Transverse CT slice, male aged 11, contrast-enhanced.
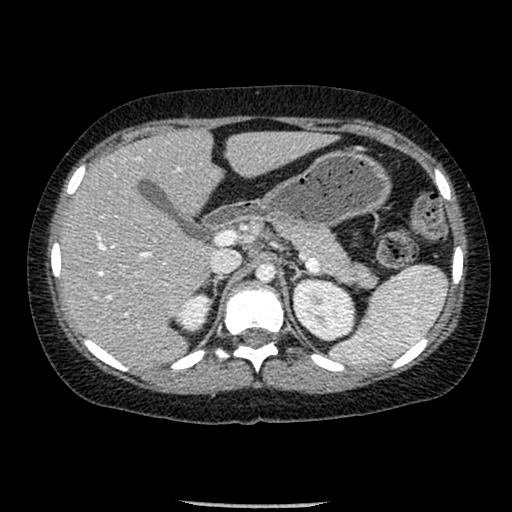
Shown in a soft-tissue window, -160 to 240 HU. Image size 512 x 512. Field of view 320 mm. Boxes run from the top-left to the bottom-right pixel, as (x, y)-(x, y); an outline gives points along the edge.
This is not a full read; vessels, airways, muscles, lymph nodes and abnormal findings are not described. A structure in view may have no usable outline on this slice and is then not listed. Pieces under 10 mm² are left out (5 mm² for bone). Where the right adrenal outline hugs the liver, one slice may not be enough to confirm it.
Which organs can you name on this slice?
Vertebral canal, liver, gallbladder, spleen, stomach, pancreas, duodenum, large bowel, right adrenal, left adrenal, right kidney and left kidney.
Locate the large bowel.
At (377, 230)-(419, 269); (412, 190)-(447, 240); area 10.6 cm².
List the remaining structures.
- Vertebral canal: (244, 330)-(266, 346)
- Liver: outline (194, 127) (209, 133) (209, 158) (223, 169) (194, 216) (183, 210) (150, 174) (140, 174) (135, 179) (135, 190) (149, 207) (209, 246) (209, 271) (205, 280) (174, 308) (168, 319) (169, 325) (187, 340) (189, 347) (167, 363) (143, 367) (112, 354) (84, 335) (72, 321) (64, 301) (61, 279) (64, 216) (76, 186) (93, 164) (142, 138); outline (253, 131) (336, 134) (339, 137) (313, 151) (244, 177) (228, 163) (224, 152) (224, 140) (234, 134); area 114.9 cm²
- Gallbladder: outline (145, 177) (157, 182) (167, 192) (178, 209) (197, 226) (197, 229) (195, 231) (191, 232) (184, 229) (173, 220) (154, 208) (141, 196) (136, 188) (136, 182) (140, 178); area 4.8 cm²
- Spleen: outline (417, 265) (439, 269) (447, 281) (443, 305) (427, 332) (405, 351) (384, 361) (352, 365) (330, 357) (327, 354) (329, 349) (350, 338) (358, 329) (375, 290) (402, 270); area 26.1 cm²
- Stomach: outline (333, 152) (360, 154) (381, 166) (389, 180) (389, 192) (379, 206) (325, 226) (270, 216) (263, 210) (262, 199) (265, 195) (286, 180) (303, 173) (321, 156); area 25.4 cm²
- Pancreas: outline (274, 217) (285, 217) (296, 224) (305, 226) (327, 227) (354, 262) (366, 266) (377, 276) (377, 284) (369, 291) (357, 290) (347, 286) (330, 272) (324, 270) (316, 259) (304, 255) (283, 237) (272, 223); area 11.8 cm²
- Duodenum: outline (249, 200) (257, 200) (259, 202) (263, 214) (262, 217) (249, 217) (237, 219) (226, 225) (213, 229) (205, 226) (202, 222) (202, 219) (205, 215) (219, 206); area 4.2 cm²
- Right adrenal: outline (220, 275) (225, 276) (217, 282) (216, 294) (213, 293) (212, 282) (203, 286) (203, 284) (209, 279)
- Left adrenal: (290, 263)-(305, 281)
- Right kidney: (174, 295)-(209, 330); area 3.6 cm²
- Left kidney: outline (305, 279) (319, 279) (330, 282) (349, 295) (353, 303) (355, 318) (352, 329) (346, 335) (338, 339) (326, 340) (310, 332) (299, 321) (294, 311) (293, 293) (296, 285); area 11.8 cm²
- Bone: (51, 244)-(60, 275); (67, 167)-(84, 193); outline (87, 340) (99, 346) (126, 369) (119, 369) (101, 360) (89, 350) (85, 343); outline (197, 351) (202, 352) (202, 354) (200, 359) (194, 364) (181, 369) (175, 369) (172, 366) (182, 358); (217, 350)-(226, 357); (226, 290)-(282, 333); outline (268, 344) (272, 344) (277, 350) (277, 352) (266, 356) (262, 360) (258, 369) (255, 368) (250, 359) (246, 357) (239, 357) (234, 354) (235, 351) (241, 346) (249, 347) (256, 350); outline (316, 354) (339, 363) (342, 366) (342, 368) (340, 370) (333, 371) (320, 366) (313, 359) (313, 356); outline (421, 340) (426, 341) (423, 349) (408, 362) (395, 367) (395, 362) (412, 346); (436, 171)-(450, 198); (452, 248)-(462, 282)
- Body surface (skin): outline (271, 84) (333, 86) (392, 100) (417, 116) (456, 161) (479, 206) (491, 263) (487, 317) (471, 365) (456, 385) (433, 399) (367, 415) (320, 421) (204, 425) (139, 415) (87, 401) (70, 389) (50, 364) (34, 328) (28, 300) (28, 238) (38, 202) (52, 172) (92, 123) (126, 102) (176, 90)